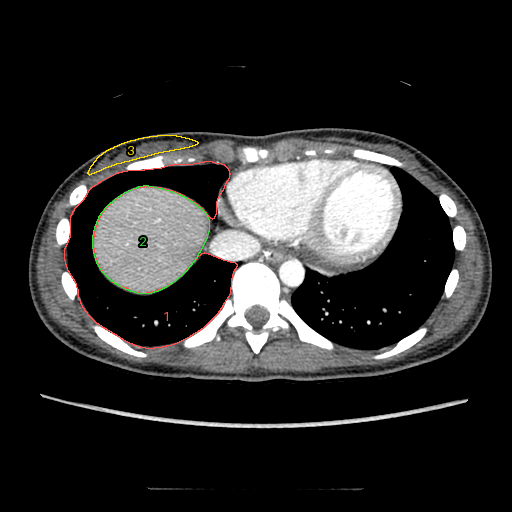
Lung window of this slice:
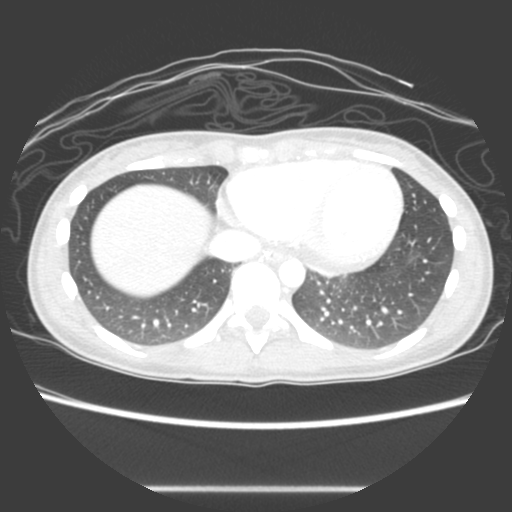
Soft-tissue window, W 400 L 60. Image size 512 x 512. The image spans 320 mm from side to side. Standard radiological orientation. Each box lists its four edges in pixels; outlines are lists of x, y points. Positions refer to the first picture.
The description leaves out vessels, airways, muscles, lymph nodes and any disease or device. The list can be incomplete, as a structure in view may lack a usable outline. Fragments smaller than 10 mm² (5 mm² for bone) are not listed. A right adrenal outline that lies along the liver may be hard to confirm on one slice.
Axial CT image, girl, 15 years old, with intravenous and oral contrast.
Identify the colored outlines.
1: right lung
2: liver
3: right breast
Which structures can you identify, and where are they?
- Spinal canal: left=244, top=304, right=271, bottom=327
- Right lung: outline (204, 161) (224, 164) (230, 173) (217, 199) (214, 218) (179, 193) (145, 186) (132, 189) (114, 200) (97, 222) (93, 247) (100, 268) (113, 282) (135, 292) (151, 292) (170, 284) (204, 252) (237, 264) (229, 296) (203, 328) (171, 345) (154, 348) (134, 345) (96, 323) (80, 303) (76, 284) (64, 260) (64, 248) (70, 236) (70, 215) (92, 186) (115, 173)
- Left lung: outline (395, 168) (408, 174) (439, 202) (451, 231) (453, 259) (439, 298) (415, 329) (379, 347) (356, 347) (336, 341) (308, 324) (294, 308) (292, 295) (302, 285) (308, 271) (328, 279) (344, 278) (367, 268) (384, 253) (398, 229) (404, 210) (402, 190) (392, 171) with a hole (322, 307) (330, 314) (321, 321) (319, 318) (323, 314)
- Heart: outline (312, 159) (344, 159) (373, 164) (387, 170) (395, 180) (401, 197) (399, 217) (386, 245) (370, 260) (352, 267) (327, 265) (297, 247) (232, 225) (218, 213) (220, 188) (236, 173) (259, 166)
- Esophagus: left=261, top=247, right=282, bottom=264
- Right breast: outline (157, 135) (176, 135) (195, 140) (198, 143) (189, 147) (159, 152) (117, 163) (89, 175) (87, 173) (96, 158) (106, 150) (130, 140)
- Left breast: outline (354, 132) (375, 133) (389, 136) (404, 142) (418, 150) (426, 158) (431, 165) (435, 176) (431, 176) (422, 172) (408, 161) (393, 154) (359, 145) (334, 142) (331, 140) (333, 138)
- Liver: outline (143, 185) (186, 197) (209, 219) (207, 238) (192, 264) (175, 281) (151, 293) (130, 291) (110, 280) (96, 263) (92, 248) (94, 226) (104, 208) (124, 192)
- Bones: left=56, top=219, right=69, bottom=243; left=62, top=273, right=76, bottom=298; left=70, top=186, right=86, bottom=204; outline (97, 326) (113, 334) (132, 349) (141, 352) (144, 355) (142, 357) (132, 355) (107, 343) (97, 334) (95, 330); left=129, top=157, right=162, bottom=169; outline (251, 262) (258, 262) (272, 272) (278, 283) (279, 299) (285, 301) (305, 324) (328, 340) (330, 348) (303, 341) (289, 321) (286, 327) (266, 328) (270, 315) (268, 310) (259, 304) (252, 305) (244, 312) (252, 333) (259, 334) (264, 331) (267, 333) (265, 342) (257, 352) (252, 349) (246, 338) (247, 329) (241, 325) (231, 326) (226, 319) (210, 341) (194, 347) (186, 346) (185, 342) (209, 324) (225, 303) (233, 298) (234, 275) (239, 268); left=244, top=148, right=267, bottom=161; outline (356, 150) (366, 150) (382, 154) (393, 158) (398, 162) (398, 164) (392, 165) (361, 158) (354, 154); outline (421, 329) (425, 330) (425, 332) (423, 336) (414, 344) (394, 355) (388, 357) (379, 357) (381, 354) (393, 349) (401, 340) (407, 336); left=440, top=195, right=455, bottom=215; left=445, top=270, right=458, bottom=296; left=454, top=226, right=465, bottom=249
- Skin surface: outline (308, 128) (358, 129) (401, 140) (445, 172) (475, 208) (489, 245) (491, 287) (481, 319) (455, 350) (415, 369) (374, 379) (315, 383) (222, 382) (147, 377) (119, 371) (74, 351) (45, 325) (30, 293) (30, 249) (50, 198) (85, 162) (112, 146) (154, 134) (221, 132) (261, 136)